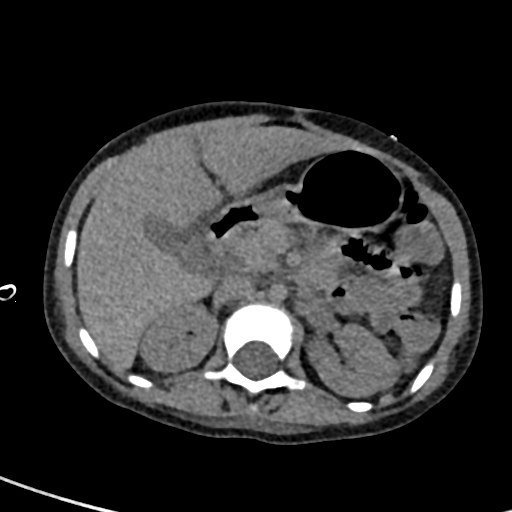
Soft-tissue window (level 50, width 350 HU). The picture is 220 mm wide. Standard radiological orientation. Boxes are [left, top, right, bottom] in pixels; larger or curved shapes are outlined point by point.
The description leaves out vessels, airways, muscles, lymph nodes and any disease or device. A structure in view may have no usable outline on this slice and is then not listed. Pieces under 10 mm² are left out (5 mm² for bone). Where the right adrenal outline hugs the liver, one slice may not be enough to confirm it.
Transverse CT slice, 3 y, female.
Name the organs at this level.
Spinal canal, liver, gallbladder, stomach, pancreas, duodenum, small intestine, large intestine, right kidney and left kidney.
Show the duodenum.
Outline 282,184 285,184 284,197 299,213 300,218 298,220 289,223 272,222 254,227 235,239 223,254 215,253 210,248 207,225 220,214 226,205 231,202 246,200; 5.6 cm².
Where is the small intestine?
Outline 300,222 381,238 400,259 429,271 424,294 399,311 384,334 378,333 366,318 347,318 336,314 302,283 281,281 276,277 294,241 293,228; 18.5 cm².
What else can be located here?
Spinal canal: [236, 342, 277, 379]
Liver: outline 250,127 297,130 348,147 298,159 238,194 231,193 200,159 199,167 221,194 221,200 213,208 188,227 182,227 154,210 144,211 138,222 142,237 157,251 174,258 183,272 209,279 214,286 206,295 177,302 156,315 142,331 131,365 126,369 118,366 101,351 90,334 78,293 82,232 102,186 124,158 149,144 193,134; 45.7 cm²
Gallbladder: outline 147,212 155,213 177,228 199,236 207,248 219,258 221,274 216,277 206,277 189,272 182,268 175,256 165,253 153,245 144,236 141,229 141,219; 4.8 cm²
Stomach: outline 343,150 368,152 389,165 399,177 402,198 388,222 359,230 317,223 304,219 286,197 287,185 297,184 316,160; 13.0 cm²
Pancreas: [230, 225, 292, 274]; 4.3 cm²
Large intestine: [190, 222, 204, 236]; [393, 312, 441, 375]; outline 408,186 413,186 425,200 443,243 444,256 433,267 421,266 402,258 394,247 394,235 401,223 401,209 405,199 405,189; 9.1 cm²
Right kidney: outline 189,302 200,302 217,320 217,333 211,347 203,359 193,367 169,373 152,369 140,353 140,344 146,329 170,308; 7.6 cm²
Left kidney: outline 351,322 373,333 399,367 397,381 369,397 348,398 332,391 319,379 308,358 308,345 312,341 317,341 329,344 341,361 347,359 351,355 351,349 344,340 341,330 345,324; 8.2 cm²
Bones: [65, 231, 75, 265]; [80, 330, 97, 355]; [130, 376, 150, 387]; outline 229,364 244,377 252,381 256,382 263,380 280,371 297,383 302,381 304,385 301,388 292,388 288,385 281,385 276,387 267,387 253,392 243,385 228,380 224,376 207,377 205,375 208,372 222,372; [224, 305, 291, 357]; [349, 402, 370, 411]; [412, 365, 432, 391]; [451, 284, 460, 315]
Skin surface: outline 228,100 314,108 364,122 397,139 421,157 445,181 463,206 473,229 481,266 483,309 479,339 473,357 457,384 438,403 412,421 374,435 293,445 199,435 159,423 109,401 76,373 56,346 44,314 44,262 56,211 75,176 107,142 149,118 184,106